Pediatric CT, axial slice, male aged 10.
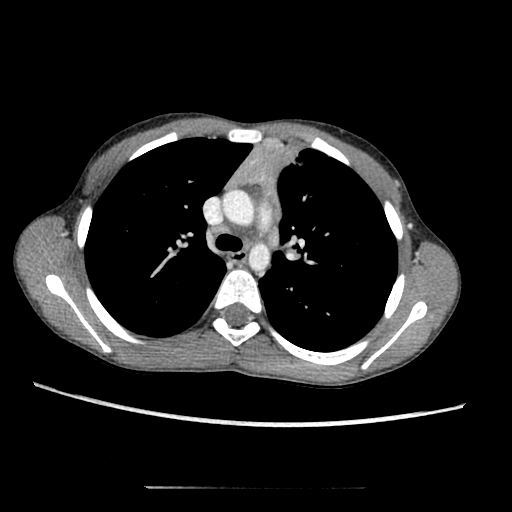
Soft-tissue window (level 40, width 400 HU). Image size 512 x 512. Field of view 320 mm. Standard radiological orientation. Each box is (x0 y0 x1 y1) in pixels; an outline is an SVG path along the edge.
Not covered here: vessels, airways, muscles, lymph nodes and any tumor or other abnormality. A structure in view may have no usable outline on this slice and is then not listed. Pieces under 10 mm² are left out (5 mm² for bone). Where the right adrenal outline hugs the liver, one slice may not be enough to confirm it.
On this slice:
Vertebral canal at (227 303 247 325). Right lung: outline M188 138L226 140L234 144H248L250 149L223 186L201 204L205 245L223 261L225 272L211 300L194 323L171 335L156 337L129 329L102 304L86 269V240L94 207L117 174L143 154Z with a hole M178 231L194 233L188 240L190 244L151 279L149 275L167 254L165 249L175 245Z. Left lung at outline M307 149L340 162L367 185L381 205L397 249V272L379 318L357 340L332 351L301 347L280 333L270 322L259 284L272 268V258L277 252L290 262L300 260L309 266L318 265L314 259L308 258L304 248L306 241L302 237L293 233L283 242L280 239L284 211L278 181L285 168L304 164L299 158L300 153Z with a hole M306 191L312 197L302 203L301 197Z. Thymus at outline M256 144L269 147L296 145L300 148L298 157L280 170L275 181L281 210V216L278 221L275 219L272 205L259 186L247 184L222 191Z. The esophagus is at (227 249 247 266). Bone at outline M49 275H56L60 279L66 293L83 318L92 328L100 340L110 349L108 352L104 351L99 342L82 323L74 309L61 296L52 293L48 289L45 279Z; outline M87 208H89L91 211V217L87 233L85 236V240L83 244L80 246L77 240V232L81 217Z; outline M88 289L92 292L103 308L116 323L130 337L136 341H129L116 335L103 324L90 305L87 296Z; outline M171 133H175L176 139L153 147L131 159L130 158L137 150L145 144L162 138Z; outline M218 318L223 319L230 329L242 330L250 322H255L258 325L259 329L247 339L237 345H234L215 328L213 323Z; (216 270 261 312); (230 129 260 141); outline M273 332L291 344L311 352H337L362 342H366V344L360 352L345 361L329 365L317 364L302 359L291 353L277 340L273 335Z; outline M316 138H319L328 145L338 150L346 158L348 162L345 163L324 151L316 147H313L312 143Z; outline M419 301H422L426 305L427 309L425 314L421 318L409 324L388 347L373 359L367 367L363 368V364L373 354L384 346L400 329L408 318L414 305Z; outline M386 202H388L392 206L400 220L402 226V235L400 238H398L392 230L386 216Z; outline M401 275L404 278V285L400 300L392 314L389 317H386V303L394 284Z. Body surface (skin): outline M174 112H199L241 122L287 118L314 120L343 128L374 146L396 169L417 213L449 249L459 269L457 303L435 338L412 360L382 377L349 387L324 389L228 372L189 375L134 373L107 365L58 336L36 313L20 287L13 261L18 238L35 218L69 195L89 160L108 139L137 122Z.